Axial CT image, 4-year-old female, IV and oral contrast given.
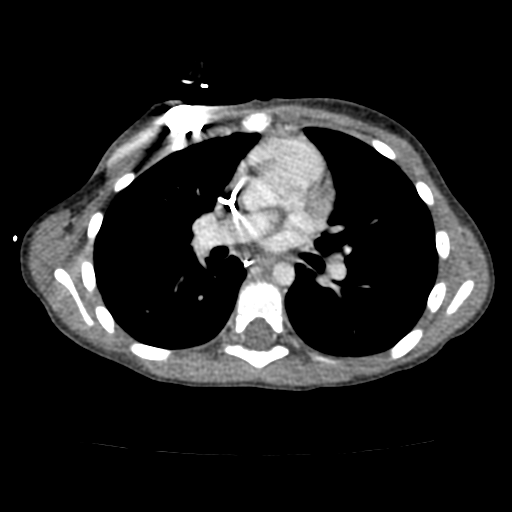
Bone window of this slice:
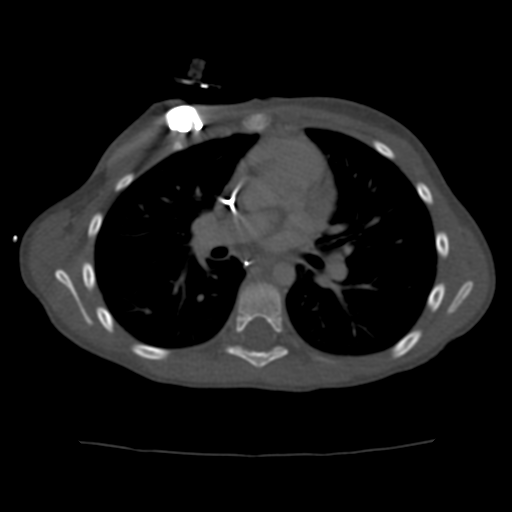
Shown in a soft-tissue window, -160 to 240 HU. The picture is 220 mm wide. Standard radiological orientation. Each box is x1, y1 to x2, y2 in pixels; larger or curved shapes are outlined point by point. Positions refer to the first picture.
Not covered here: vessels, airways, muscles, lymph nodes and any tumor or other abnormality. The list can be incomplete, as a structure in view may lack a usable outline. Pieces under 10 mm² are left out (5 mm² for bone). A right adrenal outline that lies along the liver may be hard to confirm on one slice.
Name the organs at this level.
Spinal canal, right lung, left lung, heart and esophagus.
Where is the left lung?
Outline [309, 126, 328, 127, 351, 134, 394, 161, 409, 176, 433, 217, 438, 274, 427, 297, 425, 310, 407, 334, 388, 350, 375, 355, 336, 357, 321, 353, 298, 337, 286, 316, 284, 296, 294, 278, 297, 254, 326, 229, 333, 199, 324, 161, 304, 134, 304, 129] with a hole [332, 260, 342, 267, 337, 276, 328, 270].
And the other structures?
- Spinal canal: x1=243 y1=319 x2=275 y2=349
- Right lung: outline [233, 134, 254, 134, 257, 139, 236, 163, 213, 206, 202, 210, 193, 219, 187, 243, 189, 252, 207, 272, 210, 268, 206, 260, 213, 260, 211, 253, 220, 246, 227, 252, 219, 260, 228, 260, 232, 256, 241, 263, 245, 274, 237, 288, 233, 306, 220, 329, 205, 341, 184, 347, 145, 343, 116, 320, 98, 286, 94, 248, 104, 218, 122, 192, 171, 154] with a hole [184, 270, 183, 297, 180, 287, 175, 294, 172, 290, 173, 282]
- Heart: outline [275, 136, 303, 138, 320, 155, 333, 189, 325, 222, 311, 240, 281, 252, 269, 251, 248, 242, 228, 243, 215, 223, 218, 203, 245, 157]
- Esophagus: x1=241 y1=252 x2=269 y2=272
- Bones: outline [57, 269, 62, 269, 70, 277, 86, 313, 93, 322, 91, 325, 89, 325, 83, 318, 80, 309, 70, 291, 56, 279, 54, 273]; x1=81 y1=261 x2=94 y2=291; x1=88 y1=213 x2=102 y2=238; x1=96 y1=306 x2=113 y2=332; x1=115 y1=174 x2=133 y2=190; x1=131 y1=344 x2=169 y2=360; x1=171 y1=144 x2=182 y2=149; outline [228, 346, 240, 346, 249, 351, 253, 350, 266, 352, 270, 351, 276, 346, 281, 346, 287, 350, 287, 353, 279, 358, 268, 362, 261, 367, 256, 367, 246, 360, 236, 355, 228, 353, 225, 350]; x1=235 y1=282 x2=282 y2=332; x1=244 y1=113 x2=267 y2=130; x1=373 y1=140 x2=395 y2=158; x1=392 y1=330 x2=421 y2=358; x1=416 y1=182 x2=433 y2=204; x1=428 y1=283 x2=445 y2=311; x1=436 y1=231 x2=449 y2=257; x1=447 y1=280 x2=473 y2=314
- Skin surface: outline [312, 97, 353, 102, 400, 124, 425, 149, 469, 214, 487, 245, 494, 282, 485, 310, 468, 329, 421, 363, 383, 377, 344, 386, 277, 390, 202, 387, 159, 381, 82, 347, 55, 325, 24, 278, 21, 267, 24, 237, 44, 212, 74, 192, 89, 177, 108, 148, 129, 126, 153, 107, 170, 101, 219, 105, 270, 98]